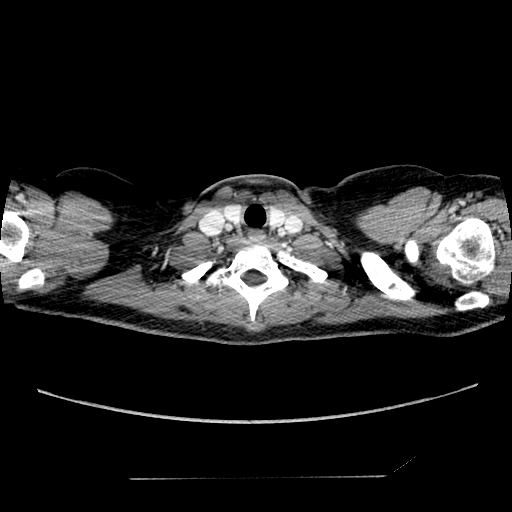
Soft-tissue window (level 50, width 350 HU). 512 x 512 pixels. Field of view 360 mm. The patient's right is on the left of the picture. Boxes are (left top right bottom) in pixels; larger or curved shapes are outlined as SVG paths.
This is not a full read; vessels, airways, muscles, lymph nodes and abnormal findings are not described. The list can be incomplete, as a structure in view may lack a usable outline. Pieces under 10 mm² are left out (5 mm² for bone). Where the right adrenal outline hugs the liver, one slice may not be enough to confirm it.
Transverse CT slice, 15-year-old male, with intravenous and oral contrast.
Anatomy:
Vertebral canal: outline M249 270H258L263 274V280L259 287L251 288L244 281L243 275L245 272Z. Esophagus: (244 229 266 237). Bone at outline M7 211L18 212V217L25 223L28 228V238L24 246L23 255L19 261H11L1 253L0 246L2 239V227L4 219L3 217L5 212Z; outline M34 269H38L42 273L43 282L34 283L29 287H21L19 283L20 278L27 272Z; outline M204 262H210L211 264L203 275L195 282L190 283L183 278L182 275L184 273Z; outline M254 246L266 247L271 259L288 283L282 289L272 292L264 298L258 304L252 319L249 304L239 292L227 284L207 282L209 277L219 268H228L240 251H246L248 248L252 249Z with a hole M252 268L264 273L268 277L267 281L259 286L246 285L242 281L241 276Z; outline M280 251L303 262L314 265L317 268L324 271L326 273V277L322 282L314 281L306 273L298 269H294L281 262L279 256Z; outline M367 253L376 254L389 269L412 290V294L405 299L391 298L375 286L369 278L362 264V259Z; outline M410 240H413L417 246L418 254L417 258L414 261L410 260L405 249L406 244Z; outline M468 218L481 220L490 230L494 250L493 259L490 262L492 267L480 277L469 281H459L453 275L452 267L447 263H442L438 259L436 252L442 239Z; outline M473 290L486 296L488 298V302L482 307L478 305L466 309H459L456 306L455 301L461 296H464Z. Body surface (skin): outline M394 164L422 166L442 174H485L499 183L510 215L511 282L504 312L492 325L449 337L380 334L232 345L153 335L84 319L27 311L10 304L1 294V213L12 180L19 172L53 176L71 168H99L156 194L176 196L196 194L216 182L245 174L269 173L300 186H328L356 172Z.